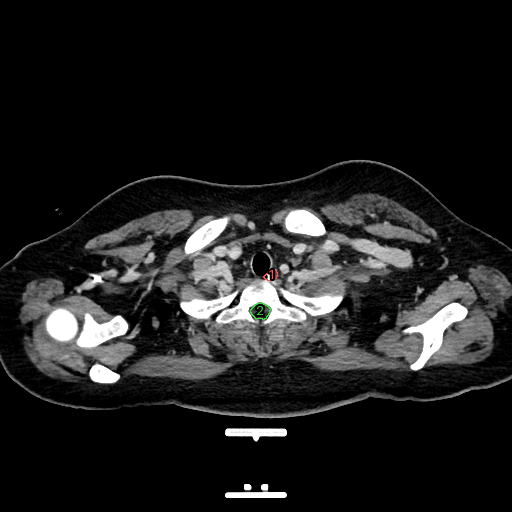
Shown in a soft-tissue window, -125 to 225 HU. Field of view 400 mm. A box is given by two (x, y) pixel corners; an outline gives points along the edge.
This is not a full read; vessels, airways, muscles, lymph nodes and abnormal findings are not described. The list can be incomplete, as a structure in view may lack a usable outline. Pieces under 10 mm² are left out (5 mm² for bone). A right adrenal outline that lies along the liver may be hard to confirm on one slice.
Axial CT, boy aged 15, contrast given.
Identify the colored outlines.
1: esophagus
2: spinal canal
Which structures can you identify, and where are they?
The spinal canal is at (250, 303)-(270, 319). Esophagus: (263, 269)-(277, 280). Bones at (46, 309)-(76, 340); outline (86, 314) (89, 314) (98, 324) (106, 323) (116, 316) (120, 316) (127, 324) (127, 328) (124, 333) (110, 337) (95, 346) (84, 347) (78, 345) (77, 341) (84, 329); (89, 364)-(119, 382); outline (235, 292) (236, 293) (234, 297) (226, 306) (214, 311) (205, 318) (192, 316) (184, 311) (181, 306) (182, 302) (190, 302) (194, 299) (211, 301) (231, 295); outline (224, 218) (226, 219) (226, 223) (223, 229) (216, 237) (202, 248) (190, 253) (186, 252) (186, 243) (189, 237) (195, 231) (208, 222); outline (265, 281) (267, 281) (275, 289) (279, 301) (284, 306) (294, 308) (302, 312) (305, 315) (305, 318) (300, 321) (276, 318) (269, 322) (265, 322) (271, 312) (271, 308) (266, 303) (258, 301) (248, 308) (248, 312) (253, 321) (245, 318) (232, 319) (225, 322) (217, 321) (217, 318) (225, 310) (228, 311) (234, 308) (240, 302) (242, 292) (246, 288) (252, 287) (252, 292) (258, 292) (264, 288) (263, 283); outline (283, 290) (306, 298) (318, 298) (322, 296) (340, 296) (341, 299) (339, 303) (331, 311) (313, 315) (303, 308) (290, 302) (284, 296) (282, 292); (286, 210)-(324, 235); outline (451, 303) (457, 303) (463, 306) (467, 310) (465, 316) (460, 320) (453, 321) (444, 329) (442, 334) (442, 342) (438, 349) (426, 360) (420, 368) (413, 369) (411, 365) (419, 358) (422, 352) (424, 337) (418, 331) (407, 332) (405, 330) (426, 322) (441, 309). The skin surface is at outline (347, 160) (370, 160) (400, 170) (425, 187) (459, 218) (511, 247) (510, 380) (443, 399) (367, 398) (306, 415) (260, 419) (178, 405) (114, 409) (69, 407) (30, 393) (1, 368) (1, 265) (27, 245) (67, 227) (109, 194) (151, 176) (181, 176) (218, 184) (271, 184) (300, 178).